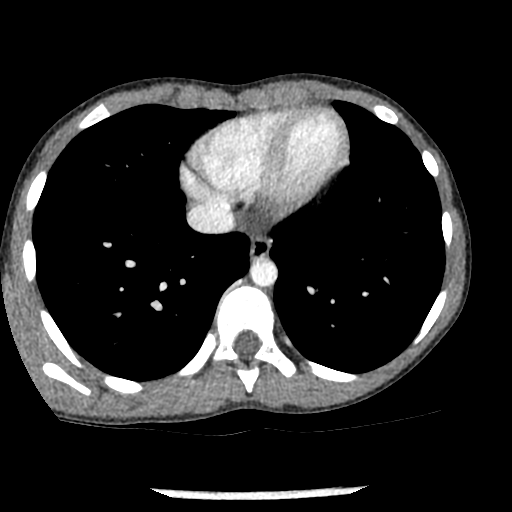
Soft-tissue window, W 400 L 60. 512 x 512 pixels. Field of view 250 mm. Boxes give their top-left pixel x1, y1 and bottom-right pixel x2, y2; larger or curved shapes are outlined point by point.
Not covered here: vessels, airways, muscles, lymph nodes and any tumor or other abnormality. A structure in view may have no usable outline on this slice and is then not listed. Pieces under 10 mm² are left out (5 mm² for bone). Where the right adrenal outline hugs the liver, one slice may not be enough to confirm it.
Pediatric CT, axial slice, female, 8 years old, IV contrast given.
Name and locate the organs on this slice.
- Spinal canal: outline [247, 331, 255, 334, 259, 338, 260, 346, 251, 358, 243, 359, 235, 351, 235, 344, 238, 335]
- Right lung: outline [149, 104, 178, 110, 200, 108, 231, 113, 231, 116, 202, 129, 185, 146, 177, 165, 177, 188, 185, 199, 186, 224, 194, 232, 207, 236, 242, 234, 249, 241, 248, 265, 247, 270, 219, 296, 199, 348, 182, 367, 160, 377, 129, 379, 97, 367, 64, 336, 38, 286, 32, 228, 48, 175, 64, 149, 91, 126, 125, 110] with a hole [127, 258, 134, 259, 138, 265, 125, 268, 123, 261] with a hole [163, 279, 168, 288, 159, 294, 157, 285] with a hole [154, 298, 164, 306, 162, 312, 149, 306]
- Left lung: outline [336, 102, 348, 102, 366, 110, 409, 139, 433, 179, 441, 209, 443, 274, 427, 314, 413, 338, 394, 357, 372, 369, 357, 372, 342, 371, 313, 361, 292, 342, 276, 308, 274, 287, 280, 272, 270, 256, 274, 239, 317, 210, 350, 167, 350, 133, 334, 106] with a hole [308, 284, 320, 290, 311, 296, 305, 290]
- Heart: outline [312, 105, 326, 106, 340, 117, 347, 134, 349, 159, 307, 203, 275, 222, 212, 203, 187, 209, 189, 200, 180, 183, 179, 167, 192, 147, 209, 131, 238, 116]
- Esophagus: x1=250 y1=238 x2=269 y2=262
- Bones: outline [28, 240, 31, 242, 35, 254, 35, 272, 30, 280, 27, 278, 25, 274, 22, 256, 24, 244]; outline [40, 172, 45, 173, 45, 181, 37, 202, 29, 210, 26, 207, 27, 193, 31, 183]; outline [42, 311, 46, 312, 53, 320, 72, 353, 79, 362, 80, 366, 72, 363, 61, 352, 51, 339, 41, 319]; outline [46, 362, 50, 362, 59, 366, 69, 376, 85, 386, 90, 391, 89, 394, 86, 395, 69, 384, 48, 376, 42, 369, 43, 365]; x1=79 y1=104 x2=109 y2=128; outline [107, 376, 135, 382, 141, 386, 141, 389, 133, 393, 119, 392, 111, 388, 105, 382]; outline [209, 334, 212, 334, 214, 336, 216, 343, 207, 359, 197, 371, 192, 374, 181, 375, 181, 370, 197, 354]; outline [242, 286, 257, 288, 267, 297, 273, 314, 271, 332, 274, 342, 295, 368, 289, 377, 273, 364, 255, 357, 262, 341, 251, 329, 242, 329, 234, 337, 232, 349, 237, 355, 235, 359, 217, 360, 214, 358, 220, 344, 217, 314, 222, 299, 231, 291]; x1=237 y1=367 x2=258 y2=392; outline [309, 362, 319, 364, 339, 372, 351, 374, 355, 376, 355, 378, 345, 382, 321, 378, 312, 371]; x1=374 y1=105 x2=397 y2=123; outline [444, 291, 446, 294, 446, 298, 439, 315, 427, 333, 416, 343, 415, 340, 420, 334, 422, 326, 434, 302, 440, 293]; x1=422 y1=151 x2=438 y2=175; x1=442 y1=212 x2=452 y2=244
- Skin surface: outline [282, 74, 321, 74, 368, 86, 398, 104, 438, 148, 455, 183, 469, 229, 469, 285, 456, 319, 440, 340, 402, 376, 373, 395, 337, 409, 314, 413, 238, 410, 195, 421, 122, 427, 85, 425, 62, 418, 34, 383, 1, 302, 1, 220, 31, 151, 42, 136, 71, 110, 121, 84, 167, 77, 237, 84]